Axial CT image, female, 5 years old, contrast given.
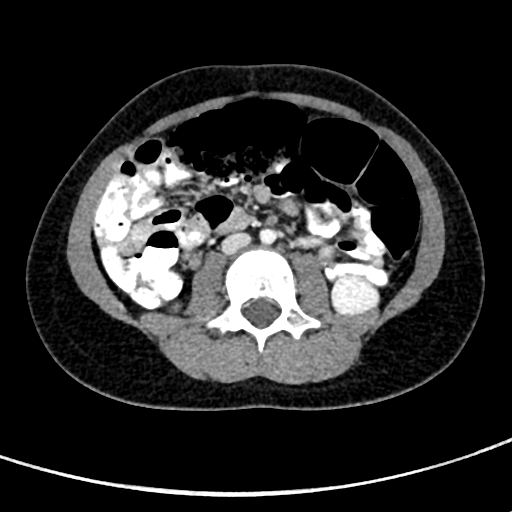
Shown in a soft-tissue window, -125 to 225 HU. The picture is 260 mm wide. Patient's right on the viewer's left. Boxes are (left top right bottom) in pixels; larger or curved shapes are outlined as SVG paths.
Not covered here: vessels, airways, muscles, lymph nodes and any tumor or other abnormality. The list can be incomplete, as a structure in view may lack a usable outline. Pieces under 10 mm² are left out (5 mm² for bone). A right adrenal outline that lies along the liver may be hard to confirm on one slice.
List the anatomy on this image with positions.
Small bowel: outline M156 135L173 153L175 164L192 175L174 188L166 200L167 204L187 208L203 196L220 192L249 211L250 224L236 232L210 237L190 249L183 248L179 233L168 226L150 229L134 251L121 252L110 243L99 246L93 224L108 183L128 152L142 140Z; outline M291 159L304 162L327 182L350 190L369 211V227L386 255L385 268L390 279L387 284L378 285L353 272L341 273L329 281L317 255L295 242L305 233L303 216L298 214L294 217L278 207L260 203L252 196L251 187Z
Large bowel: outline M158 228L169 229L177 234L180 256L171 268L182 277L183 286L175 298L151 310L129 298L113 281L103 265L101 249L104 246H112L120 254L136 253L142 248L149 233Z; outline M249 97H272L294 102L314 117L349 118L372 128L388 141L409 169L421 207L416 243L402 261L395 263L391 259L374 231L371 206L349 187L321 176L299 153L277 163L253 181L232 186L218 184L178 164L176 153L165 140L166 133L173 126L205 108Z
Right kidney: (166 301 183 313)
Left kidney: (331 275 379 315)
Bone: outline M254 250L274 252L287 263L293 279L295 301L307 316L317 322L316 326L305 329L298 336L285 330L276 331L260 346L255 336L246 330H223L212 324L230 305L226 286L230 267L240 256Z with a hole M261 295L273 298L280 305L281 313L268 327L258 329L241 314L240 308L246 300Z
Body surface (skin): outline M267 63L317 66L354 78L397 107L445 158L473 213L483 254V299L469 338L456 358L429 381L401 395L355 407L172 410L132 405L93 391L75 380L53 359L38 335L28 306L27 258L48 200L97 132L123 105L149 85L198 66Z